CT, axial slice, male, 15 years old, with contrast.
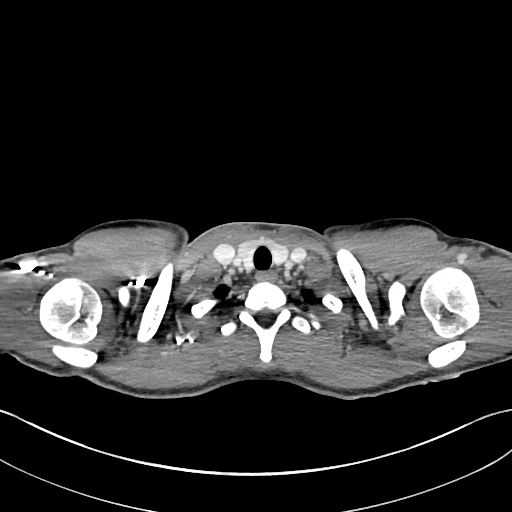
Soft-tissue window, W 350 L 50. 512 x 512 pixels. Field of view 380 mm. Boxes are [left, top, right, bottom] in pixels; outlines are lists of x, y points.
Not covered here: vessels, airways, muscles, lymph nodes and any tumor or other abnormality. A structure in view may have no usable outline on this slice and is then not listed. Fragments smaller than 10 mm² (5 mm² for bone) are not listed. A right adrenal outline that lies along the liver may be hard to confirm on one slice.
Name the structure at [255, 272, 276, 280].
Esophagus.
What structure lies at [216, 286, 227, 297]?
Right lung.
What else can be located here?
Spinal canal: [256, 309, 274, 326]
Left lung: [305, 292, 312, 300]
Bones: outline 70,278 89,284 101,304 101,315 96,324 96,333 91,339 83,343 73,343 52,335 40,321 40,303 44,295 56,284; [53, 346, 96, 367]; [119, 287, 128, 304]; outline 168,264 171,264 172,266 172,277 170,292 164,313 155,333 146,341 140,341 138,339 138,332 144,310 153,289 158,282 162,270; outline 207,299 213,300 214,304 200,317 196,317 191,311 192,307; [221, 323, 235, 335]; outline 283,309 286,309 290,314 289,317 277,329 271,346 271,358 269,361 266,362 260,357 261,348 259,338 255,330 244,323 239,317 240,314 243,311 245,311 253,318 254,321 262,329 268,330 275,323 277,317; [245, 282, 285, 310]; [292, 318, 309, 332]; [313, 322, 319, 328]; [322, 294, 342, 312]; outline 341,249 347,250 360,265 364,275 365,294 375,317 377,323 376,327 372,325 365,314 339,267 337,253; [388, 282, 405, 324]; outline 445,268 461,270 470,279 479,314 473,325 451,337 444,337 436,332 420,303 422,289 426,281 433,274; [428, 341, 465, 366]
Skin surface: outline 385,218 422,220 451,236 478,240 510,251 510,359 449,379 353,399 332,397 272,379 248,379 198,395 158,399 121,393 80,377 51,375 0,353 0,261 58,246 93,226 127,219 160,220 197,235 232,222 270,222 323,230 335,225